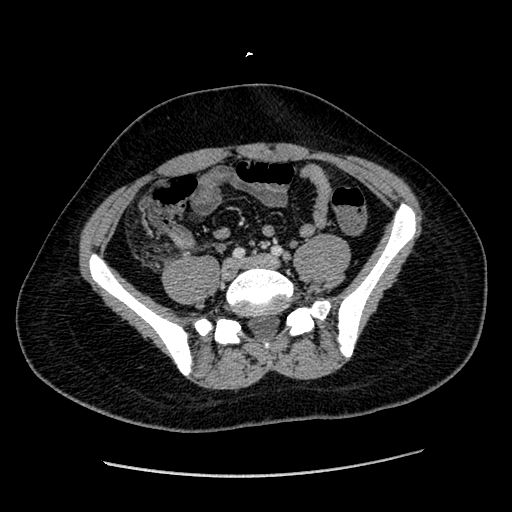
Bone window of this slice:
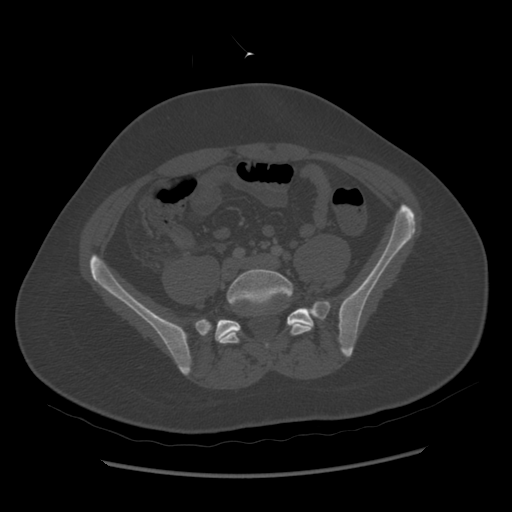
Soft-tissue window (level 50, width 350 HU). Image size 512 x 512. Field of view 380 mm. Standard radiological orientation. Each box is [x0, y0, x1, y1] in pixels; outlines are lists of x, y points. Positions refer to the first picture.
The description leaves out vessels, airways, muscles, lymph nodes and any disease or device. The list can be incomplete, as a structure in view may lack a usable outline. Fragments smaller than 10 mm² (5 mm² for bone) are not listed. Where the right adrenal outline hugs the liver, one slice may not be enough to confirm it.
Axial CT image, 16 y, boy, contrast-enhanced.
Outlined structures:
Large intestine at outline 194,171 199,176 199,182 178,214 182,235 178,238 158,231 140,210 140,199 147,188 156,180; [330, 186, 366, 236]; 21.4 cm². Small intestine at outline 241,158 262,162 290,161 296,168 318,165 330,185 326,200 326,226 317,227 309,236 300,233 300,228 311,222 318,192 317,187 302,175 291,181 286,206 272,208 251,192 225,181 220,184 217,204 210,212 203,214 195,210 192,202 208,168 229,166; 25.9 cm². The bones are at outline 93,255 97,256 103,262 116,281 131,296 156,315 179,326 183,330 186,334 190,356 190,370 187,374 184,374 180,370 163,340 152,326 94,280 89,267 90,258; [195, 319, 210, 335]; [215, 319, 240, 344]; [227, 268, 292, 304]; outline 317,301 327,301 329,303 329,308 325,316 321,319 310,314 309,315 313,321 311,329 293,335 290,332 292,327 286,323 288,316 298,308 304,307 309,310; outline 402,204 409,207 414,213 415,231 390,260 369,293 361,311 352,352 349,356 346,356 340,349 342,345 338,339 340,334 338,313 341,303 361,284 377,263 388,243 396,214. Skin surface: outline 240,84 288,86 337,106 424,166 450,192 469,218 481,241 487,266 485,319 479,341 468,361 437,389 409,403 354,417 284,421 209,433 178,433 125,423 87,409 52,389 29,366 16,332 16,305 20,289 52,226 98,160 129,124 152,107 190,92.